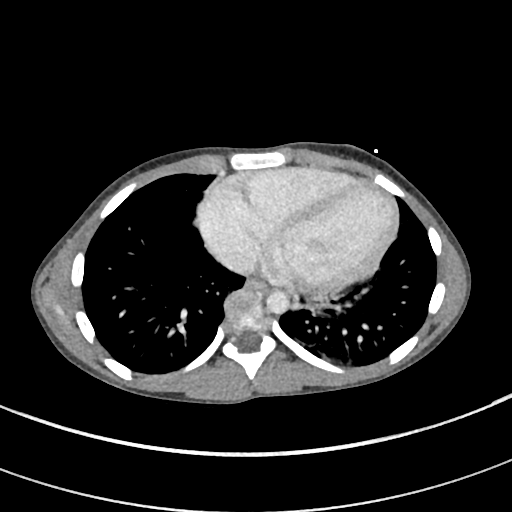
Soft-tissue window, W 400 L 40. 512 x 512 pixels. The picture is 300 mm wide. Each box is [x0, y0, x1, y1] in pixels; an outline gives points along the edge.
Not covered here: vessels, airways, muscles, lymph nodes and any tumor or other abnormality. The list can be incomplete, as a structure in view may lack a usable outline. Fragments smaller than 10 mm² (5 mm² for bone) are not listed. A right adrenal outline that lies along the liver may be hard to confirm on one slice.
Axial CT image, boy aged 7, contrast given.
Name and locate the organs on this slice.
Right lung: outline 175,174 212,177 195,204 191,225 199,234 206,252 219,265 241,276 243,283 229,289 223,296 223,317 213,338 197,356 176,369 147,373 121,363 97,337 84,306 84,262 92,238 108,216 137,190 with a hole 184,306 188,310 186,338 179,333 167,338 168,329 179,320 179,311. The heart is at outline 276,167 321,168 350,174 375,184 392,197 397,209 396,229 380,259 369,271 339,287 300,288 242,271 212,251 199,224 200,208 208,192 233,174. Vertebral canal: [236, 329, 261, 350]. Esophagus: [249, 278, 266, 288]. Left lung: outline 399,201 406,204 425,229 435,257 435,284 419,328 386,355 369,363 357,362 349,356 328,354 314,343 290,336 280,326 280,319 286,313 305,310 313,318 324,320 329,328 331,320 346,314 372,289 382,260 398,237 401,223. The bone is at [71, 253, 83, 285]; outline 78,312 82,312 86,316 93,328 94,334 91,342 88,341 81,332 76,319 76,314; outline 131,184 135,185 128,195 112,211 102,217 102,210 107,203 118,192; outline 106,359 112,359 126,367 130,371 131,378 124,379 112,371 106,365 104,361; outline 219,328 221,328 223,332 223,337 213,353 203,363 192,369 186,370 187,366 201,355 213,342; outline 264,336 269,336 275,342 275,344 273,349 264,358 251,379 241,364 232,358 228,357 223,352 223,347 227,343 230,343 237,349 237,352 240,354 250,354 258,352 260,350 260,346; [231, 152, 284, 169]; outline 274,321 289,338 317,358 339,368 341,372 333,372 323,369 301,358 274,333 272,329; [374, 175, 403, 196]; outline 413,337 417,338 415,345 400,360 395,363 391,363 390,355 392,352; [428, 228, 441, 254]; [429, 283, 444, 313]. The body surface (skin) is at outline 294,142 346,144 377,155 401,173 449,227 467,260 470,290 459,319 438,345 406,368 371,383 318,393 258,397 230,405 184,403 136,395 92,377 57,349 34,311 32,281 49,251 110,184 140,164 172,152 213,146 262,148.